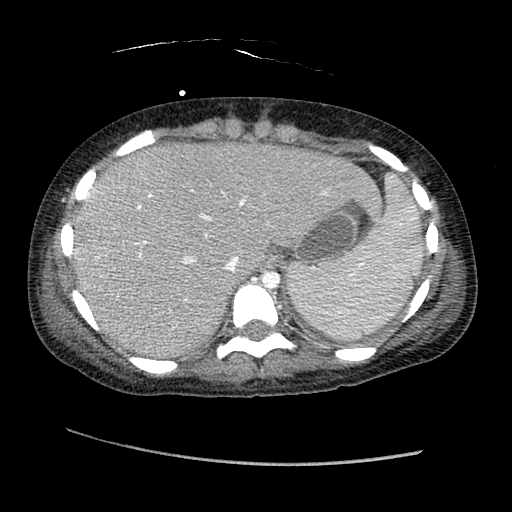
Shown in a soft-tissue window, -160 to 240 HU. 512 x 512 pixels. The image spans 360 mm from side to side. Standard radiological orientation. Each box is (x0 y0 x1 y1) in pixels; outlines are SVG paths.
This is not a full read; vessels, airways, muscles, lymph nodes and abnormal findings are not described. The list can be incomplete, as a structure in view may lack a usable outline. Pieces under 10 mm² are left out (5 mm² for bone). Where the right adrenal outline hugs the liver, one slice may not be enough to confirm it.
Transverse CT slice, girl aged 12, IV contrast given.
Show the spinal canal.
Outline M251 320H260L268 326L267 333L258 340H254L247 337L244 334V326Z.
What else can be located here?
Liver: outline M170 142H255L335 154L353 162L371 178L379 193L382 216L373 221L355 199L328 211L306 228L295 245L274 244L261 264L233 287L223 318L205 345L162 358L135 353L112 340L96 318L76 267L75 228L86 196L106 169L139 150Z
Spleen: outline M388 171L402 180L419 212L422 224L419 275L407 300L380 329L363 339L336 341L314 329L297 311L288 290V267L291 262L308 265L328 262L344 255L365 238L384 218V175Z
Stomach: outline M335 212L347 215L353 222L355 233L350 245L340 253L322 260L308 262L298 259L295 256V250L303 236L319 220Z
Bones: outline M67 224L73 231L72 251L69 255H66L62 251L60 239L61 230Z; outline M74 291L79 293L86 301L98 328L97 329L91 326L78 310L72 296V293Z; outline M91 170L95 174L94 181L87 191L88 192L85 198L78 199L75 196L76 187L80 180Z; outline M146 131H150L152 133L154 140L153 142L122 155H118L116 153L128 141Z; outline M135 357L155 360H167L173 362L176 366L168 372L160 374L152 373L136 366L131 361V359Z; outline M273 333H279L293 345L290 348H273L261 356H255L241 350L231 351L222 357L218 356V348L220 346L225 345L234 337H242L252 341H261Z; outline M248 284L258 285L263 288L271 297L274 302L273 305L277 314V321L274 324H269L257 318L251 319L240 327L236 326L233 322V305L235 295L240 288Z; outline M356 347H370L373 348L375 351L369 357L357 361L343 360L336 355V353L341 349Z; outline M371 145L374 147L381 148L395 156L406 169L402 171L392 167L370 149Z; outline M426 280L429 284L426 296L418 308L409 317L404 319L409 311L410 303L416 292Z; outline M414 182L424 190L431 203V207L425 209L417 202L412 191V185Z; outline M432 222L438 233L437 250L433 252L429 250L425 239L426 232Z
Skin surface: outline M220 96L289 98L348 108L395 126L429 151L449 178L463 209L477 272V298L472 318L464 333L449 349L423 363L363 383L319 393L196 397L135 395L116 391L66 365L44 346L32 323L28 305V252L38 208L61 165L89 136L123 116L182 97Z